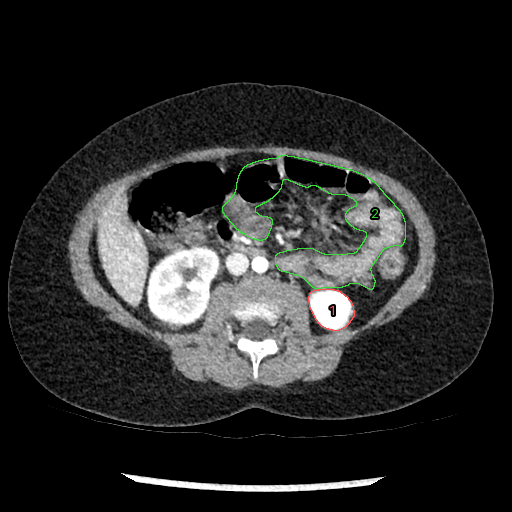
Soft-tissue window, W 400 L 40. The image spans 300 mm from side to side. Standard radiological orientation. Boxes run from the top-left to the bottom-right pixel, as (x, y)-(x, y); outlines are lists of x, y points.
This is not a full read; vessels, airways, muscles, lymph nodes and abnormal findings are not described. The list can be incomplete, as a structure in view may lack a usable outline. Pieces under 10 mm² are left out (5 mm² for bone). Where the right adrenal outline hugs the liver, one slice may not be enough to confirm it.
Axial CT image, female, 8 years old, IV contrast given.
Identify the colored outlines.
1: left kidney
2: small bowel
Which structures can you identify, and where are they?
Liver: outline (119, 192) (123, 192) (127, 214) (148, 254) (143, 293) (134, 307) (129, 305) (112, 286) (101, 264) (97, 244) (97, 224) (102, 208) (113, 194); area 13.4 cm². Large bowel at outline (190, 160) (216, 160) (226, 164) (233, 174) (233, 190) (205, 215) (209, 232) (203, 243) (158, 253) (149, 246) (130, 217) (126, 204) (128, 191) (142, 176); (377, 247)-(406, 279); area 27.2 cm². Right kidney at outline (197, 247) (210, 248) (219, 257) (217, 272) (210, 283) (207, 306) (202, 315) (189, 325) (180, 326) (163, 322) (154, 316) (148, 306) (147, 284) (150, 270) (158, 260) (169, 254); area 15.1 cm². Duodenum at outline (221, 217) (225, 218) (230, 224) (233, 232) (233, 238) (236, 241) (248, 246) (264, 247) (265, 255) (251, 255) (242, 253) (223, 245) (218, 239) (214, 230) (215, 221); area 2.6 cm². Small bowel at outline (280, 155) (361, 173) (374, 181) (400, 210) (405, 221) (404, 242) (401, 246) (385, 248) (371, 266) (375, 280) (372, 289) (358, 283) (314, 288) (302, 277) (281, 271) (275, 264) (277, 253) (297, 248) (313, 248) (325, 254) (355, 252) (366, 233) (346, 221) (346, 211) (356, 205) (347, 195) (331, 194) (315, 185) (305, 187) (284, 179) (279, 191) (255, 208) (260, 215) (272, 219) (269, 233) (262, 240) (240, 232) (224, 215) (222, 206) (234, 193) (242, 168); area 39.0 cm². The left kidney is at (308, 289)-(354, 330); area 5.2 cm². Bone at outline (256, 304) (260, 306) (264, 304) (263, 307) (271, 312) (274, 317) (268, 318) (261, 314) (252, 314) (244, 318) (236, 314) (237, 310) (241, 312) (248, 308) (249, 305); outline (241, 338) (248, 339) (253, 342) (261, 342) (266, 339) (272, 339) (276, 343) (276, 351) (273, 353) (266, 354) (260, 359) (257, 365) (256, 377) (254, 376) (254, 367) (250, 354) (245, 350) (241, 350) (237, 346) (237, 342). The body surface (skin) is at outline (233, 82) (301, 86) (358, 102) (404, 130) (458, 185) (483, 234) (493, 285) (493, 307) (489, 327) (475, 358) (445, 387) (408, 406) (369, 417) (304, 419) (248, 409) (203, 425) (150, 427) (115, 421) (73, 407) (46, 389) (30, 372) (10, 324) (8, 277) (18, 232) (41, 189) (67, 159) (118, 120) (173, 96).